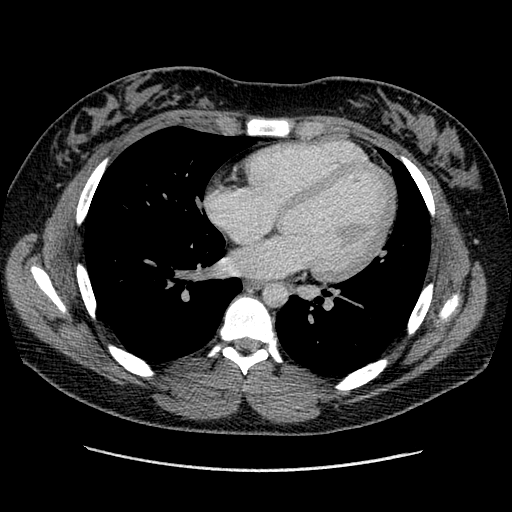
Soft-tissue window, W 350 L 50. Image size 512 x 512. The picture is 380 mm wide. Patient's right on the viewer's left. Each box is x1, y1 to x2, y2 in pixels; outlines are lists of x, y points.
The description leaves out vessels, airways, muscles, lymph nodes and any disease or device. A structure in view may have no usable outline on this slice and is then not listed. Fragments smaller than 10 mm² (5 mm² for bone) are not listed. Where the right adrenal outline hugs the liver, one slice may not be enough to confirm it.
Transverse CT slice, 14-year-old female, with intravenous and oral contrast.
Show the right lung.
Outline [174, 126, 218, 136, 245, 136, 254, 142, 228, 157, 211, 174, 203, 194, 196, 193, 193, 197, 199, 213, 205, 215, 222, 236, 222, 255, 208, 265, 199, 261, 193, 269, 171, 265, 172, 274, 163, 279, 165, 284, 160, 291, 169, 290, 177, 280, 181, 280, 184, 283, 179, 298, 187, 303, 190, 300, 187, 287, 190, 282, 236, 278, 241, 283, 241, 290, 231, 298, 215, 331, 203, 345, 172, 359, 153, 361, 129, 350, 98, 306, 86, 262, 86, 219, 96, 189, 114, 161, 139, 140] with a hole [163, 191, 168, 195, 167, 202, 161, 196] with a hole [143, 257, 153, 259, 158, 266, 150, 268, 141, 260].
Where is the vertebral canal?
At x1=235 y1=338 x2=260 y2=351.
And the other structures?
- Right breast: outline [164, 69, 211, 74, 223, 82, 225, 97, 215, 107, 170, 109, 139, 119, 87, 155, 60, 184, 54, 185, 49, 181, 39, 163, 38, 148, 44, 133, 64, 113, 113, 84]
- Heart: outline [321, 136, 359, 138, 387, 162, 394, 183, 395, 210, 385, 242, 363, 267, 334, 282, 288, 282, 241, 273, 230, 258, 223, 232, 204, 209, 206, 186, 226, 162, 249, 148, 270, 141]
- Esophagus: x1=244 y1=279 x2=265 y2=291
- Left lung: outline [383, 151, 405, 167, 427, 210, 429, 257, 423, 282, 405, 324, 376, 357, 346, 373, 321, 373, 299, 363, 287, 352, 278, 336, 276, 319, 292, 296, 320, 306, 327, 312, 337, 298, 364, 309, 361, 303, 343, 295, 338, 285, 361, 272, 374, 259, 381, 264, 388, 254, 385, 246, 396, 224, 400, 199, 392, 166, 382, 156] with a hole [312, 304, 316, 322, 309, 324, 306, 318]
- Left breast: outline [331, 78, 369, 80, 405, 90, 431, 102, 467, 131, 490, 164, 500, 189, 500, 210, 496, 221, 481, 227, 461, 221, 451, 209, 446, 192, 434, 173, 396, 141, 342, 115, 317, 114, 303, 109, 301, 96, 306, 87]
- Bone: outline [33, 267, 39, 268, 47, 275, 56, 295, 65, 308, 63, 311, 39, 286, 31, 270]; outline [105, 160, 106, 162, 103, 171, 91, 197, 87, 211, 79, 222, 76, 218, 76, 215, 81, 193, 95, 169]; outline [78, 266, 81, 266, 84, 269, 89, 280, 91, 291, 93, 293, 93, 297, 95, 300, 95, 306, 93, 311, 94, 314, 92, 316, 86, 307, 78, 284]; outline [110, 347, 117, 348, 140, 359, 148, 367, 151, 374, 148, 376, 143, 376, 133, 373, 126, 369, 113, 356, 110, 351]; x1=210 y1=347 x2=219 y2=355; outline [243, 297, 257, 300, 267, 312, 273, 334, 272, 339, 275, 341, 275, 349, 281, 360, 280, 361, 277, 361, 270, 353, 270, 344, 268, 342, 247, 336, 230, 340, 226, 340, 222, 337, 221, 330, 224, 326, 229, 308, 234, 302]; outline [227, 347, 233, 348, 240, 357, 249, 357, 258, 350, 264, 349, 267, 352, 267, 357, 251, 365, 244, 373, 233, 360, 226, 357, 223, 354, 222, 351]; x1=248 y1=119 x2=288 y2=135; outline [381, 360, 385, 361, 385, 364, 382, 369, 374, 377, 365, 383, 347, 390, 342, 390, 337, 387, 353, 372]; outline [402, 158, 405, 158, 412, 163, 419, 170, 427, 182, 433, 198, 433, 213, 430, 211, 426, 204, 416, 182]; outline [430, 285, 432, 287, 432, 293, 427, 311, 420, 324, 412, 332, 410, 332, 408, 324, 410, 316, 420, 295]; outline [454, 296, 457, 297, 457, 304, 453, 310, 446, 317, 444, 317, 441, 314, 441, 311, 444, 305, 448, 301, 450, 302]
- Body surface (skin): outline [166, 66, 197, 66, 236, 80, 278, 84, 301, 84, 332, 76, 366, 78, 414, 92, 456, 118, 488, 156, 510, 218, 510, 293, 495, 344, 484, 368, 469, 381, 389, 419, 334, 433, 297, 436, 220, 435, 143, 425, 90, 407, 58, 390, 33, 371, 20, 354, 1, 293, 1, 218, 12, 181, 43, 132, 78, 100, 123, 76]